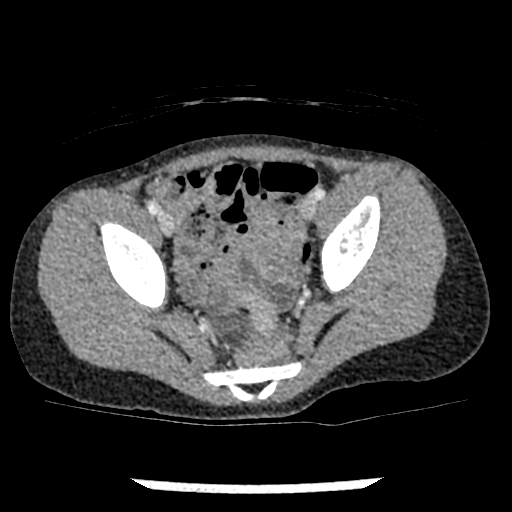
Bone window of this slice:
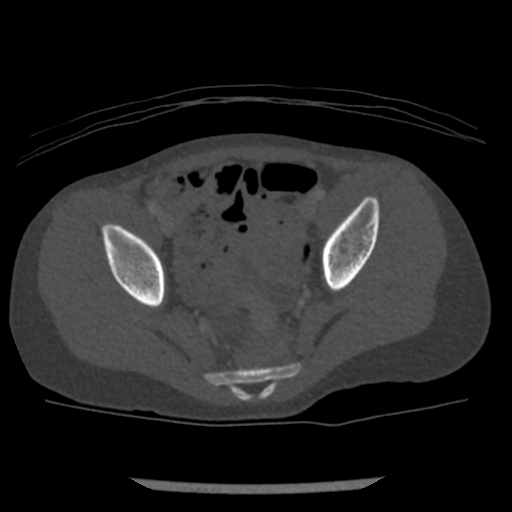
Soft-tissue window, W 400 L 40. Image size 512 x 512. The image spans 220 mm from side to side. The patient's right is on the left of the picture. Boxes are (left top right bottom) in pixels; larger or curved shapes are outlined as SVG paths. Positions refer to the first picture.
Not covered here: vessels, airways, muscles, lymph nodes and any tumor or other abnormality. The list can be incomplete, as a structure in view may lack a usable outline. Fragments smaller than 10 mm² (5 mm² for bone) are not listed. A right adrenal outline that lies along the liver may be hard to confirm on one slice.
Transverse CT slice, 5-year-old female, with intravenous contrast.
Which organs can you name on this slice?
Large intestine, small intestine and rectum.
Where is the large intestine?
Outline M199 167L211 168L216 207V232L211 241L204 243L188 241L180 231L172 212L153 199L148 191L149 183H156L176 172Z; (259 159 319 205).
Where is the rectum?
Outline M231 287L249 288L276 307L279 321L288 331L291 340V352L285 360L269 366L249 368L238 366L235 359L236 353L251 337L252 327L250 322L231 306L227 295L228 289Z.
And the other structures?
Small intestine: outline M223 161L256 166L260 188L265 192L278 193L274 202L294 209L307 226L313 243L311 268L294 305L284 313L263 294L243 285L227 287L225 296L233 312L223 317L187 305L178 292L173 269L174 235L177 232L194 245H205L215 240L218 211L214 167Z
Skeleton: outline M106 223L118 224L139 236L151 246L158 256L164 271L165 282L164 297L158 306L151 307L141 304L116 281L108 265L103 245L101 227Z; outline M292 363L300 364L301 367L299 371L291 377L278 379L274 390L265 398H260L258 396L274 381L273 379L249 383H234L233 384L236 387L252 396L248 400H242L233 394L228 385H214L204 377L207 373L230 372L240 368L249 369L256 367L266 368L284 366Z; outline M366 196L375 197L379 204V225L375 246L363 267L349 284L334 291L330 289L323 277L322 249L338 224Z
Outer skin contour: outline M234 134L278 135L380 152L404 160L425 174L461 217L485 276L489 320L485 336L474 354L453 371L439 377L358 385L329 394L293 415L270 419L200 420L106 408L72 400L39 382L22 358L10 317L14 265L22 239L34 218L54 196L79 180L185 142Z